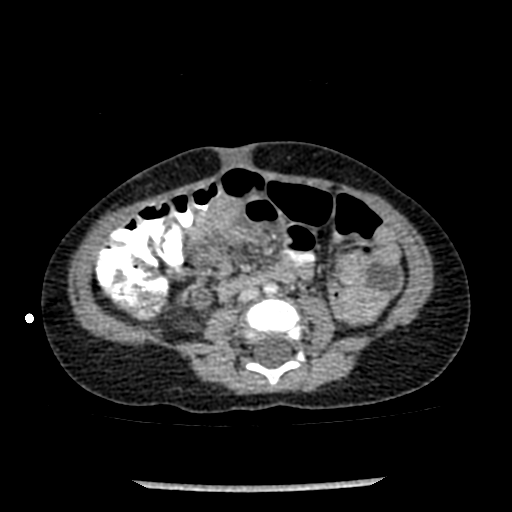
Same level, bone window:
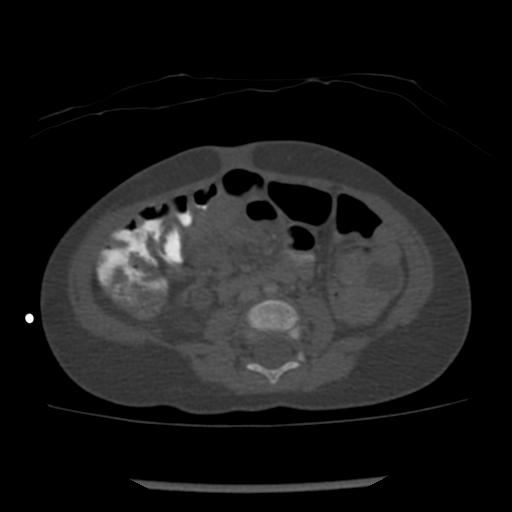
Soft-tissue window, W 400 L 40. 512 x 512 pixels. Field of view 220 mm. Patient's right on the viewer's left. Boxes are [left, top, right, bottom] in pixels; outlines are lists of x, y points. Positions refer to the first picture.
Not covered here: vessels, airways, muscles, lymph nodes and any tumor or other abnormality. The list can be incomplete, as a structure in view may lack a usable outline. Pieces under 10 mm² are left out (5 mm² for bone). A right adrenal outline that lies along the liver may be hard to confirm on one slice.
Axial CT image, female, younger than 2 years, with intravenous and oral contrast.
Structures:
- Small intestine: outline 234,165 253,168 277,178 349,192 382,214 400,244 405,277 401,290 375,323 351,327 334,317 340,310 344,289 335,277 336,257 328,224 317,235 312,279 299,278 291,284 272,280 262,285 249,285 228,303 218,302 202,310 187,309 178,304 177,295 196,279 175,273 152,253 146,228 134,212 146,204 199,186; about 48.2 cm² on this slice
- Large intestine: outline 131,216 142,225 147,236 148,249 163,268 169,285 164,307 147,321 131,316 116,305 101,289 94,275 94,258 98,247 113,229; [327, 278, 342, 311]; about 10.4 cm² on this slice
- Skeleton: [246, 361, 299, 384]; [247, 299, 299, 339]
- Outer skin contour: outline 265,141 306,142 354,158 412,198 440,225 459,255 469,289 469,322 453,359 438,376 415,391 388,401 343,409 273,408 197,414 162,406 123,405 86,390 56,358 39,318 44,275 62,238 109,192 162,160 195,148